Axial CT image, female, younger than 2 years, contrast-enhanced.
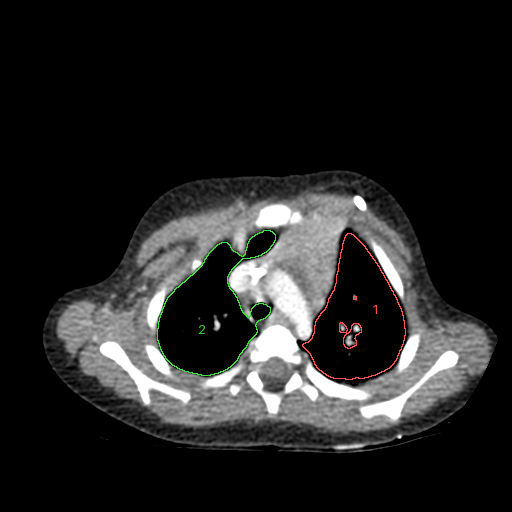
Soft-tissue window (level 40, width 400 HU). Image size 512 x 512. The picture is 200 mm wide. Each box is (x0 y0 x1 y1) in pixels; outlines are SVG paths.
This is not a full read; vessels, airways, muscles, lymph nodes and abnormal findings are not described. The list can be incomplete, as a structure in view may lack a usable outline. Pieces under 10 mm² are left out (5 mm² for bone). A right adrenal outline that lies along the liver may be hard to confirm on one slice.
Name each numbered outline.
1: left lung
2: right lung
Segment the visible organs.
[{"structure": "right lung", "location": ["outline M263 230L275 234L270 248L261 255L243 258L227 277L229 287L248 317L255 304L263 303L270 307L269 314L256 323V334L237 360L218 373L201 375L172 365L163 355L157 340L158 321L167 297L202 264L217 244L227 242L242 256L249 239Z"]},
{"structure": "spinal canal", "location": ["(260 360 289 385)"]},
{"structure": "esophagus", "location": ["(264 312 286 325)"]},
{"structure": "left lung", "location": ["outline M347 233L353 234L365 246L379 266L401 308L405 328L403 344L389 368L375 375L352 379L326 375L316 367L302 346L312 337L315 321L334 289L342 243Z with a hole M354 323L360 326L361 331L355 335L356 344L348 348L343 338Z"]},
{"structure": "bones", "location": ["outline M107 341L115 342L123 350L131 364L145 376L155 382L163 384L175 390L186 392L189 395L188 400L184 402L177 397L151 387L147 391L149 402L145 403L142 399L138 386L129 373L113 359L104 355L100 351V346Z", "(146 345 169 374)", "(148 295 162 325)", "(193 260 199 267)", "outline M271 325L283 326L290 332L295 339L297 353L309 361L315 371L332 382L361 390L368 395L364 399L330 396L307 376L301 375L302 385L311 386L317 391L315 399H311L300 386L287 392L285 390L286 384L295 372L288 361L276 355L258 361L245 372L241 371L233 375L223 385L209 386L205 384L209 379L228 372L246 351L255 350L257 348L254 342Z", "outline M253 371L257 373L262 383L261 390L266 394H274L279 398L277 411L275 413H272L268 410L263 396L254 389L248 382L247 377Z", "(259 206 303 225)", "outline M447 351H452L457 355L456 362L448 368L437 371L426 379L405 400L401 408L400 414L397 418L392 419L385 414H375L370 417H366L362 414L361 408L389 401L400 396L413 387L431 369L438 359Z", "outline M377 247L381 250L397 276L401 286V294L398 293L397 288L380 261L375 250Z", "(399 335 418 370)"]},
{"structure": "skin surface", "location": ["outline M326 169L359 172L385 187L409 217L429 273L441 295L452 305L486 322L495 332V346L481 377L465 403L449 418L419 439L371 451L328 454L193 449L148 435L107 415L75 394L55 374L42 346V327L48 311L68 290L97 282L110 273L120 260L141 216L162 193L197 178L286 175Z"]}]